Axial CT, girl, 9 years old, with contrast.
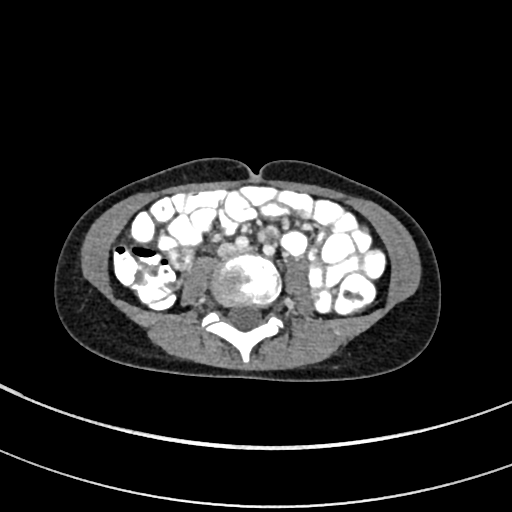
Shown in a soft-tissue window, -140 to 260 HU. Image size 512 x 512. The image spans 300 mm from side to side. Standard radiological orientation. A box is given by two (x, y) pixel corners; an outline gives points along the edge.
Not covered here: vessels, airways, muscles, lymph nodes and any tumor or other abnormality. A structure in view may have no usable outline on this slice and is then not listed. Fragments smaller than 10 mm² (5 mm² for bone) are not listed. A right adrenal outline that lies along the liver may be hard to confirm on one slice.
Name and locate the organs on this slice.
[{"structure": "small intestine", "location": ["outline (245, 186) (292, 190) (308, 194) (315, 200) (333, 201) (348, 209) (371, 230) (371, 247) (380, 248) (385, 253) (383, 273) (372, 280) (361, 271) (348, 271) (335, 289) (332, 310) (325, 314) (317, 313) (310, 296) (306, 254) (292, 255) (275, 241) (261, 243) (257, 239) (262, 227) (273, 224) (282, 233) (299, 230) (313, 240) (321, 226) (315, 221) (292, 216) (282, 216) (276, 221) (251, 219) (242, 223) (230, 236) (214, 228) (204, 238) (190, 266) (185, 271) (176, 269) (168, 254) (156, 244) (157, 229) (181, 214) (190, 192)"]},
{"structure": "large intestine", "location": ["outline (177, 193) (187, 195) (181, 212) (159, 224) (154, 230) (153, 240) (155, 247) (167, 256) (181, 275) (182, 285) (175, 303) (167, 309) (156, 311) (143, 304) (117, 278) (112, 263) (112, 245) (142, 210)", "(333, 272)-(376, 315)"]},
{"structure": "bones", "location": ["outline (211, 313) (216, 314) (222, 322) (230, 325) (240, 332) (249, 332) (265, 324) (271, 318) (278, 319) (281, 322) (281, 325) (274, 334) (258, 341) (251, 348) (248, 359) (244, 360) (240, 351) (232, 343) (208, 330) (203, 324) (202, 322) (205, 317)", "(224, 255)-(280, 303)"]},
{"structure": "skin surface", "location": ["outline (201, 158) (228, 158) (251, 167) (280, 160) (308, 162) (373, 188) (399, 205) (426, 235) (439, 271) (439, 317) (424, 349) (405, 365) (372, 377) (340, 381) (273, 381) (201, 377) (131, 367) (101, 357) (75, 340) (64, 327) (54, 299) (56, 265) (75, 223) (90, 207) (115, 190) (166, 168)"]}]